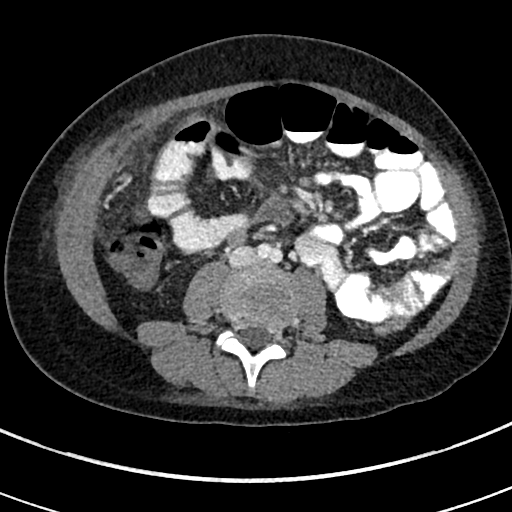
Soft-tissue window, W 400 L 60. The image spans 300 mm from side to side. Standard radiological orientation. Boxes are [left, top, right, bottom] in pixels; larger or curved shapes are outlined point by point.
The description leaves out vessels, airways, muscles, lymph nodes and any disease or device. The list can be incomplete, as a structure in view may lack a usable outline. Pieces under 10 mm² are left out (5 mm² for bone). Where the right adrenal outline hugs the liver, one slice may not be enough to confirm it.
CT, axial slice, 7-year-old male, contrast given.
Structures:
Small intestine at outline 276,82 301,82 322,88 384,118 412,137 424,150 449,200 458,249 450,281 419,314 413,317 399,314 373,323 344,315 320,275 311,266 301,263 293,250 293,239 304,228 350,220 358,213 358,195 349,185 335,181 319,186 311,178 316,170 337,170 371,179 380,170 372,163 374,154 367,149 346,159 336,156 318,140 301,145 286,143 258,160 252,179 209,183 203,179 210,158 206,147 187,183 189,203 201,217 241,212 272,192 289,197 296,206 296,216 286,226 257,222 238,227 219,243 186,257 177,254 170,245 165,222 151,213 147,205 152,168 165,139 181,120 193,112 246,88 with a hole 419,195 427,222 419,229 417,239 414,241 409,235 402,234 389,252 367,245 366,255 376,264 385,265 397,258 422,258 446,250 450,253 443,259 430,260 422,270 410,270 375,290 366,270 347,272 339,256 339,247 346,235 384,211 394,212 409,207. Large intestine: outline 123,201 141,206 161,223 164,231 166,251 163,264 155,286 145,292 131,286 107,261 95,242 96,222 100,213; [371, 316, 411, 337]. Bones: outline 226,331 231,332 232,335 230,336 235,338 252,357 273,344 278,345 285,352 285,355 280,358 271,358 265,361 260,367 255,378 255,384 252,387 248,384 246,370 241,359 236,354 223,349 217,343 219,336. The skin surface is at outline 244,34 318,38 357,48 383,60 414,81 439,105 479,159 510,230 510,325 484,363 435,397 368,419 313,425 246,427 172,423 107,409 68,391 49,378 20,345 1,292 1,260 22,191 44,154 75,118 122,81 184,50.